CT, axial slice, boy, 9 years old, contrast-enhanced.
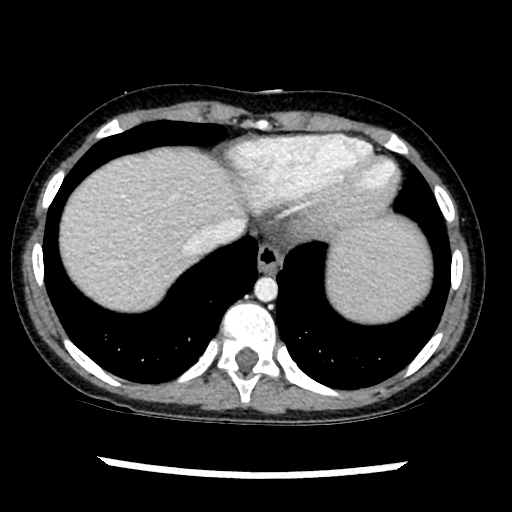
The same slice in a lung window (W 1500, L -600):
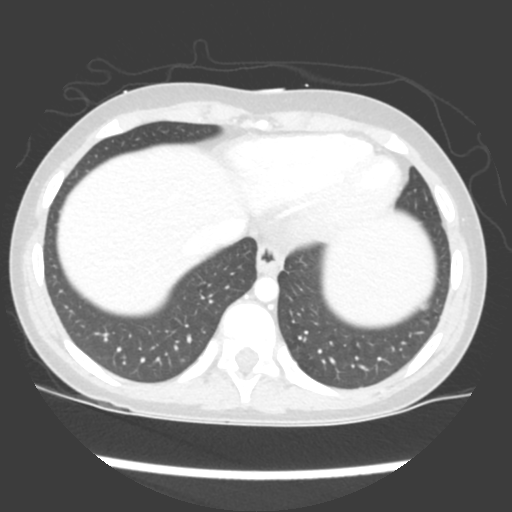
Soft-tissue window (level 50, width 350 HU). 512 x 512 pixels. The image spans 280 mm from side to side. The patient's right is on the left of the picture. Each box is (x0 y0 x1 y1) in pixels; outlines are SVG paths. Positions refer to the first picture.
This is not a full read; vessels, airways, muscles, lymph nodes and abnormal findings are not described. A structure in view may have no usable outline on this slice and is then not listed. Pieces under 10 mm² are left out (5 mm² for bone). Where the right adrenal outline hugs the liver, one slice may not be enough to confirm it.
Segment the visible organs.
- Right lung: outline M162 120L213 124L220 127L221 132L216 137L194 143H161L121 153L88 171L65 197L57 220L55 244L67 281L83 298L106 312L119 316H144L162 306L174 285L189 270L246 237L257 245V276L253 284L226 307L205 348L190 365L164 381L147 383L113 373L72 340L46 287L44 234L48 211L64 179L95 144L137 126Z
- Liver: outline M182 146L209 152L234 175L245 193V212L204 225L185 243L182 253L196 255L197 258L170 284L156 305L141 312L106 307L86 294L64 266L59 249V228L64 208L79 184L105 164L139 152Z
- Heart: outline M284 134L355 136L372 145L375 154L390 157L399 169V184L389 211L338 229L328 239L310 238L290 246L273 242L250 213L243 183L219 153L235 138Z
- Spinal canal: (235 347 258 371)
- Esophagus: (258 243 279 272)
- Left lung: outline M411 167L429 187L449 245V286L439 320L419 350L388 377L352 389L321 383L300 368L280 332L278 275L291 252L314 247L321 255L323 299L340 320L359 328H383L425 310L436 282L434 248L422 224L396 207Z
- Spleen: outline M392 214L413 222L421 231L432 260L431 283L424 298L401 317L382 323H359L335 309L326 293L325 272L332 237L340 230Z
- Skeleton: (32 244 43 284); outline M60 172L63 174L61 183L50 203L45 207L42 202L47 185L51 179Z; outline M66 340L69 341L87 356L106 375L119 384L112 385L81 366L72 357L66 348L64 343Z; (97 120 121 137); outline M211 342H215L217 350L206 368L200 374L185 381H180V378L200 360Z; outline M241 304L256 305L266 311L271 318L274 328L271 359L278 369L277 375L263 372L255 373L253 368L259 359L257 352L248 345L236 352L234 355L238 367L234 372L236 376L242 380H249L258 376L250 391L249 400L246 402L242 400L240 391L228 371L218 366L222 357L224 342L236 339L225 329L226 315L232 308Z; (258 121 266 127); outline M283 346L296 366L304 374L312 380L332 390L336 394H320L303 388L290 381L286 376L284 368L278 360V351Z; (385 135 407 153); outline M439 333L441 334V339L431 355L414 372L407 375L406 374L411 363L427 343Z; outline M437 186L440 187L447 194L452 203L454 209V216L451 220H448L445 217L436 199L435 189Z; (451 250 462 288)
- Outer skin contour: outline M162 84L355 94L401 112L429 135L449 160L467 191L481 231L485 258L483 300L473 334L456 364L432 390L398 411L359 421L323 425L209 423L141 415L93 399L75 390L50 368L22 325L12 291V237L22 200L43 160L81 119L117 96Z